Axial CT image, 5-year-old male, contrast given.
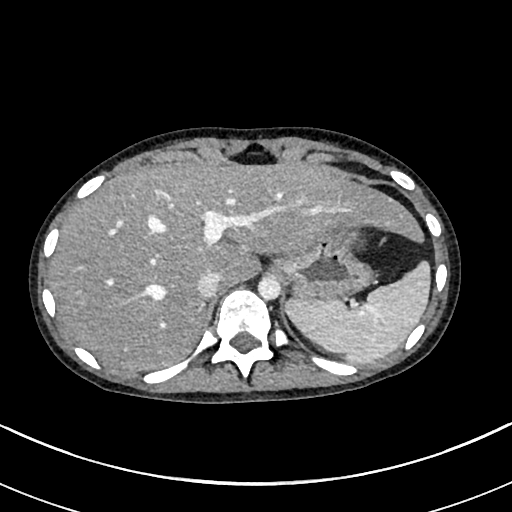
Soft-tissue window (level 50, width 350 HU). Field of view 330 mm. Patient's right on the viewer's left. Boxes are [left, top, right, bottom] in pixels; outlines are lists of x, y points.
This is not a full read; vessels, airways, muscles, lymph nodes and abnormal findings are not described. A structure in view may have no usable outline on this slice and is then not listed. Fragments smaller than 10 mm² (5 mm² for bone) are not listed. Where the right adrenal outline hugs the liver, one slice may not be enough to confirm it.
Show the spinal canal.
At [232, 332, 255, 352].
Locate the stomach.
Outline 347,229 357,229 365,234 364,248 352,254 371,268 373,279 361,289 347,295 323,298 296,296 292,291 290,277 293,258 306,252 324,238; 17.6 cm².
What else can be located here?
- Liver: outline 180,163 298,165 330,172 373,188 399,203 416,221 424,240 419,242 374,226 343,227 330,231 299,252 255,253 258,269 230,283 220,285 221,275 216,271 205,273 199,279 198,289 207,300 207,307 199,335 190,349 163,367 145,370 118,367 101,360 66,334 48,284 48,268 62,226 82,199 133,170; 174.2 cm²
- Esophagus: [271, 258, 291, 271]; 1.0 cm²
- Spleen: outline 423,260 429,266 425,308 404,340 380,357 348,361 345,353 325,349 308,338 286,312 285,303 290,298 338,299 353,310 366,302 369,292 400,280; 31.6 cm²
- Bones: [42, 290, 54, 315]; [44, 229, 58, 256]; [75, 348, 99, 368]; outline 98,176 103,177 101,183 92,192 83,197 79,197 78,192 81,187 91,179; outline 186,360 187,363 181,370 161,382 148,383 144,379 145,376 148,374 163,369 167,369; [195, 331, 216, 354]; outline 241,290 251,292 265,304 269,319 266,339 268,349 272,353 272,356 268,359 255,360 245,376 237,364 230,359 212,361 222,340 217,332 217,326 224,300 233,292 with a hole 240,330 247,330 258,338 262,345 246,354 238,352 228,341; [276, 330, 286, 345]; outline 313,358 320,358 336,363 349,365 353,367 355,371 347,375 335,374 318,365 313,360; outline 393,171 401,172 406,175 413,182 413,188 408,189 399,184 392,177 391,172; [405, 325, 424, 348]; [426, 214, 440, 235]; [436, 265, 446, 290]
- Skin surface: outline 207,126 306,126 340,132 387,152 424,182 441,204 455,233 461,277 449,322 440,339 421,360 370,385 332,395 247,403 184,403 103,389 76,374 53,353 36,322 28,287 34,241 51,209 80,178 121,150 166,132